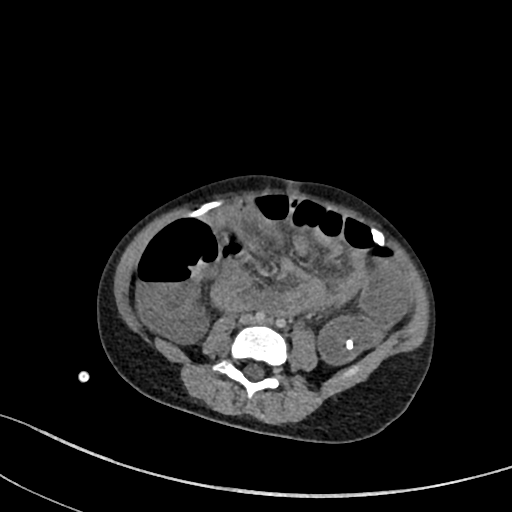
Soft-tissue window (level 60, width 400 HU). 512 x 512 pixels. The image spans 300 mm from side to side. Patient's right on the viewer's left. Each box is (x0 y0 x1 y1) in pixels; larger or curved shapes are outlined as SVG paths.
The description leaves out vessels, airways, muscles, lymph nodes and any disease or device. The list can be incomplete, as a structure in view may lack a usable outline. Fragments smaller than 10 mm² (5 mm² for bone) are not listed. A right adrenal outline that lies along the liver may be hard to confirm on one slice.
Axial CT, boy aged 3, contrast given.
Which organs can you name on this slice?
Small bowel and large bowel.
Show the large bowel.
Outline M185 214L208 222L214 228L220 246L215 277L201 281L209 327L200 341L188 346L152 334L134 313L135 267L144 244L165 223Z; (253 192 290 221); outline M381 243L389 245L399 261L408 291L407 311L375 347L363 351L346 365L330 364L318 350V333L332 318L357 309L366 281L368 255Z.
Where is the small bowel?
Outline M244 195L250 197L257 213L269 222L285 221L290 216L292 196H299L368 224L373 229L376 244L367 252L365 278L354 296L339 307L289 317L271 315L264 310L215 311L209 303V291L220 270L221 239L215 226L201 215Z.
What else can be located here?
- Bone: outline M223 362L233 366L250 382L255 383L267 378H274L277 381V385L275 387H265L262 389H258L250 395L248 394L246 387L241 382L233 379L226 373L216 369L215 367Z; (232 326 285 365)
- Body surface (skin): outline M247 174L318 182L353 194L393 225L414 250L427 273L435 302V337L429 367L404 411L370 437L346 443H316L217 423L147 397L117 372L106 355L98 331L96 301L102 272L118 242L138 221L169 200L204 184Z